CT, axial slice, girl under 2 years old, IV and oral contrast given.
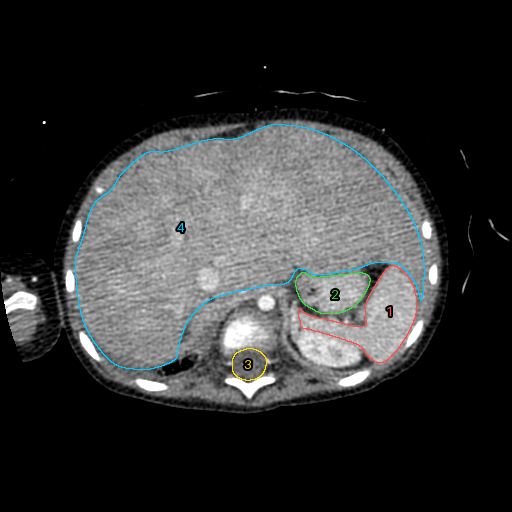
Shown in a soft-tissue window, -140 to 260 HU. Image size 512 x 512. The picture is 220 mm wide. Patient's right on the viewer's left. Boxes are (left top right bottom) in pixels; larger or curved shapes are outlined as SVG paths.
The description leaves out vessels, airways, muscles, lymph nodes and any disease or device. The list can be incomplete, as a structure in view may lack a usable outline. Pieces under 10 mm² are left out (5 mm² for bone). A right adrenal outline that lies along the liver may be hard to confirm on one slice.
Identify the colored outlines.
1: spleen
2: stomach
3: spinal canal
4: liver
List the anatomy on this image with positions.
Liver: outline M271 124L302 126L327 134L359 153L384 177L409 212L419 235L424 264L421 300L414 281L394 262H374L328 274H312L298 268L284 284L235 291L205 302L185 325L177 356L171 362L150 369L114 364L89 335L77 297L75 258L92 205L133 161L146 152L172 150L213 138H237Z. Right lung: (162 358 188 372). Spinal canal at (232 348 266 380). Left adrenal gland at (290 300 298 341). Stomach at (295 272 370 313). Left kidney at (297 330 361 367). Spleen at outline M392 265L400 268L413 284L416 313L406 337L387 360L376 362L355 343L300 326V308L311 316L363 326L366 322V300L382 273Z. Skeleton: (5 292 35 312); (66 270 74 291); (72 221 81 241); (80 332 99 359); (136 379 166 390); (224 318 261 347); (226 376 274 397); (339 371 368 386); (406 321 422 346); (422 221 431 238); (428 265 437 283). Outer skin contour at outline M286 105L333 110L376 126L408 155L435 199L448 238V296L433 336L411 366L395 377L354 395L260 412L232 413L171 407L117 393L98 382L66 347H55L36 356L27 355L20 349L1 306V255L46 252L56 238L76 191L111 148L137 130L171 116L251 111Z.